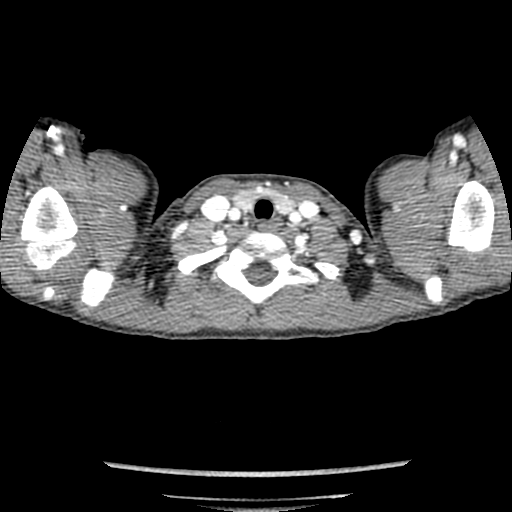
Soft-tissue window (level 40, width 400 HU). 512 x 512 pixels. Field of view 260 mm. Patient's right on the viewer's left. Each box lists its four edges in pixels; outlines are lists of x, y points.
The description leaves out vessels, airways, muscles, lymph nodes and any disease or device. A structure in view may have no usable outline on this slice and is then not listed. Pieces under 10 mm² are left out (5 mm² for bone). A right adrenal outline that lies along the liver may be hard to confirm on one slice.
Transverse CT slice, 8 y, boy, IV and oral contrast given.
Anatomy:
| Structure | Location |
|---|---|
| Spinal canal | left=246, top=263, right=274, bottom=284 |
| Esophagus | left=269, top=221, right=284, bottom=234 |
| Skeleton | outline (45, 187) (53, 188) (66, 203) (77, 226) (77, 231) (72, 236) (74, 246) (67, 254) (60, 256) (47, 269) (36, 269) (37, 266) (31, 261) (25, 249) (31, 241) (23, 240) (21, 231) (23, 217) (31, 199); left=82, top=269, right=111, bottom=305; outline (220, 246) (226, 247) (221, 255) (211, 261) (199, 265) (188, 274) (182, 273) (178, 268) (180, 261) (187, 256) (203, 253); outline (235, 249) (244, 253) (250, 253) (248, 255) (251, 261) (240, 271) (253, 286) (261, 287) (269, 284) (278, 274) (278, 270) (275, 269) (272, 260) (286, 253) (295, 265) (304, 267) (315, 274) (317, 280) (315, 282) (301, 282) (298, 284) (284, 283) (262, 300) (253, 301) (238, 289) (228, 285) (217, 274) (217, 268) (224, 260) (227, 261) (229, 259) (231, 252); outline (254, 232) (260, 234) (270, 233) (277, 236) (281, 239) (284, 246) (282, 248) (270, 251) (262, 243) (247, 242) (246, 241); left=316, top=262, right=338, bottom=279; left=426, top=277, right=441, bottom=301; left=448, top=181, right=494, bottom=251 |
| Outer skin contour | outline (52, 118) (71, 124) (91, 146) (125, 152) (138, 158) (150, 169) (161, 194) (167, 199) (179, 196) (212, 176) (279, 174) (314, 182) (351, 207) (360, 204) (370, 175) (382, 162) (393, 156) (421, 152) (449, 125) (469, 122) (487, 147) (510, 209) (510, 289) (441, 315) (397, 323) (375, 331) (284, 340) (177, 340) (131, 335) (86, 325) (30, 305) (1, 289) (1, 209) (28, 139) (42, 121) |